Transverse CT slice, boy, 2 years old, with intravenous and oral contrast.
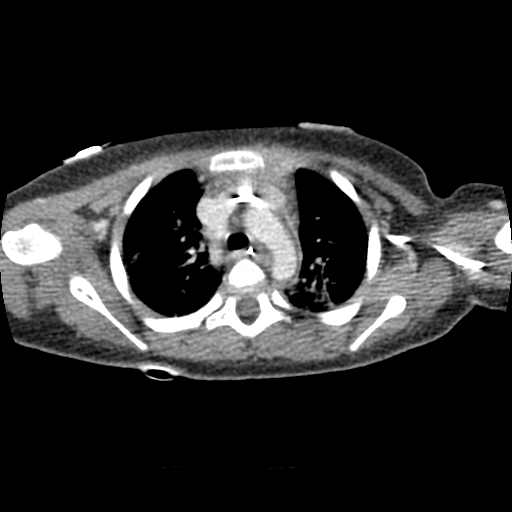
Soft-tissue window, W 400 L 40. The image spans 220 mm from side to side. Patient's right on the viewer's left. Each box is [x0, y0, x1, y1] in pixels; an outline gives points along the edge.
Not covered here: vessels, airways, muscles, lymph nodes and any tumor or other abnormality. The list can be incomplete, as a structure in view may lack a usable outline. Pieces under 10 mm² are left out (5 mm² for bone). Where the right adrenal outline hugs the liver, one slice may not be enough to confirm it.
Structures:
[{"structure": "vertebral canal", "location": ["[236, 293, 259, 319]"]},
{"structure": "right lung", "location": ["outline 183,170 193,174 200,191 194,208 198,224 186,224 196,239 185,250 189,257 183,264 193,264 204,256 199,268 212,268 219,281 200,304 168,314 154,309 135,292 129,269 137,261 138,254 125,255 124,234 140,202 167,177 with a hole 179,215 185,222 181,232 173,228"]},
{"structure": "left lung", "location": ["outline 301,170 316,174 342,192 355,207 365,229 367,246 363,272 352,292 341,301 335,301 330,295 329,287 334,283 324,272 328,257 317,255 304,266 296,185 297,173"]},
{"structure": "esophagus", "location": ["[242, 243, 262, 260]"]},
{"structure": "bone", "location": ["[2, 224, 61, 264]", "outline 76,276 85,279 91,285 109,313 133,336 146,346 144,349 140,348 105,315 79,300 72,294 70,291 70,281", "outline 114,243 117,246 119,256 125,272 127,292 130,301 117,288 112,275 110,257", "[124, 177, 151, 213]", "outline 216,294 220,295 221,303 218,307 205,316 195,327 181,329 173,332 161,332 156,331 150,327 145,321 146,318 163,319 187,316 205,306", "outline 261,293 264,293 267,296 269,302 275,310 280,313 284,312 289,316 289,320 275,321 253,336 243,335 227,324 219,325 210,329 206,326 207,319 219,311 225,305 226,300 229,297 235,298 235,313 239,320 247,326 251,325 257,319 261,311 257,298", "[210, 151, 263, 170]", "[228, 260, 263, 287]", "[272, 291, 288, 307]", "[321, 302, 359, 325]", "[331, 171, 358, 201]", "outline 393,295 400,295 403,297 405,300 404,308 398,314 384,320 355,349 351,349 351,345 382,314 390,298", "[367, 227, 380, 279]", "[495, 222, 510, 253]"]},
{"structure": "body surface (skin)", "location": ["outline 298,123 338,125 379,140 410,158 441,190 473,183 495,188 510,207 507,211 511,227 510,299 497,307 475,311 440,337 387,359 347,370 293,377 227,381 183,378 63,357 29,347 17,338 1,304 0,237 1,208 18,188 72,155 100,144 173,132"]}]